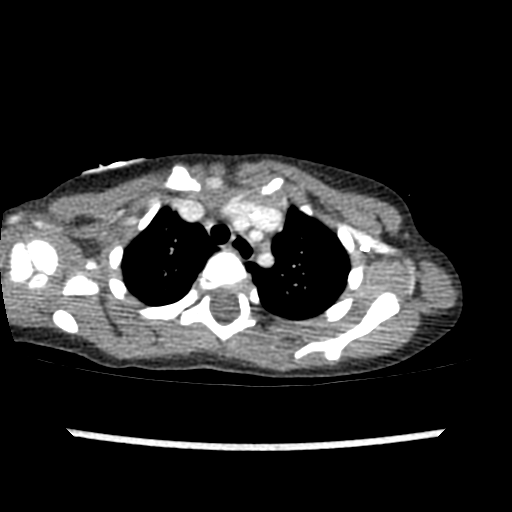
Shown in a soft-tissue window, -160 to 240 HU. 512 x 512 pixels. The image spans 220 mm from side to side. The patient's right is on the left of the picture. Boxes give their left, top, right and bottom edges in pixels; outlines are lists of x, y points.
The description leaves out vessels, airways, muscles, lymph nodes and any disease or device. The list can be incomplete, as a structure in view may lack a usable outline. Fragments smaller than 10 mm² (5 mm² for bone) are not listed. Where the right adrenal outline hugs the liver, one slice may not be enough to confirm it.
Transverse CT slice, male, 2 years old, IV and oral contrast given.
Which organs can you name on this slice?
Spinal canal, right lung, left lung, thymus and esophagus.
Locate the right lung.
Outline (165, 207) (184, 221) (197, 223) (208, 232) (213, 226) (224, 225) (229, 230) (229, 237) (207, 258) (181, 298) (164, 305) (150, 305) (128, 289) (122, 259) (129, 244).
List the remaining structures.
Spinal canal: left=212, top=293, right=238, bottom=321
Left lung: outline (292, 208) (330, 232) (342, 247) (349, 265) (339, 294) (324, 309) (308, 317) (291, 317) (268, 309) (249, 270) (250, 264) (263, 270) (274, 266) (276, 256) (272, 245) (283, 231)
Thymus: outline (236, 189) (246, 190) (266, 196) (280, 194) (282, 197) (282, 205) (280, 207) (275, 207) (261, 204) (247, 199) (242, 193) (238, 193) (231, 196) (215, 211) (210, 211) (206, 208) (198, 197) (193, 195) (196, 193) (219, 192) (224, 190)
Esophagus: left=228, top=231, right=256, bottom=260
Skeleton: left=10, top=240, right=57, bottom=288; left=53, top=310, right=77, bottom=332; left=62, top=274, right=98, bottom=295; left=86, top=262, right=95, bottom=269; left=109, top=246, right=122, bottom=268; left=109, top=278, right=125, bottom=299; left=138, top=202, right=159, bottom=229; outline (193, 289) (196, 291) (197, 297) (191, 304) (182, 310) (183, 312) (196, 306) (204, 297) (208, 296) (209, 311) (213, 319) (218, 324) (225, 326) (237, 319) (241, 313) (238, 297) (241, 293) (247, 298) (249, 306) (248, 318) (254, 320) (254, 324) (222, 339) (200, 321) (182, 324) (180, 322) (182, 316) (181, 312) (169, 319) (147, 318) (140, 312) (150, 307) (161, 307) (174, 304); left=166, top=166, right=200, bottom=191; left=200, top=252, right=246, bottom=288; left=252, top=292, right=257, bottom=301; left=262, top=178, right=282, bottom=194; outline (386, 292) (395, 296) (399, 306) (397, 312) (380, 322) (368, 333) (348, 342) (341, 350) (337, 359) (328, 359) (322, 350) (310, 351) (298, 358) (295, 356) (297, 351) (312, 342) (320, 342) (336, 338) (356, 326) (362, 320) (374, 301); left=300, top=204, right=311, bottom=214; left=326, top=298, right=352, bottom=321; left=338, top=229, right=354, bottom=252; left=348, top=266, right=362, bottom=289
Outer skin contour: outline (184, 153) (286, 155) (348, 170) (388, 187) (406, 205) (422, 233) (453, 266) (461, 287) (461, 308) (457, 319) (439, 339) (400, 363) (366, 373) (320, 378) (261, 378) (198, 370) (113, 368) (21, 339) (1, 305) (1, 216) (92, 168) (123, 160)